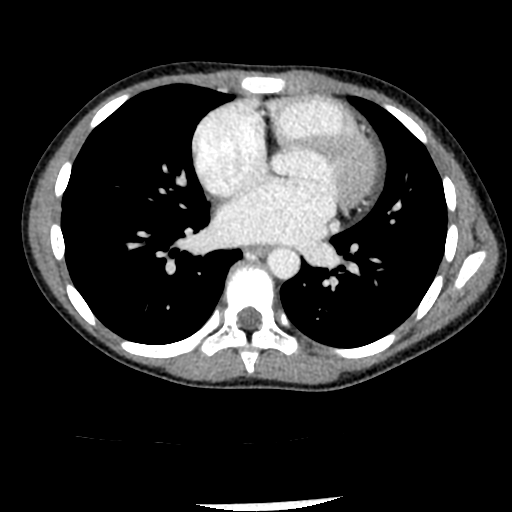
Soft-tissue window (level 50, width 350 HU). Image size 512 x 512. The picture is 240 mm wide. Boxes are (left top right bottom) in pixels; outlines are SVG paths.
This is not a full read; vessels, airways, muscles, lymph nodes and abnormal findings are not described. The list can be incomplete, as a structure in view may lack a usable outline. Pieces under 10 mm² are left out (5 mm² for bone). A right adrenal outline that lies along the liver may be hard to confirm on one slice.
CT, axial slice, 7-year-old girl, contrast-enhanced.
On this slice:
Right lung: outline M173 84L206 88L227 95L228 99L199 119L189 145L191 165L207 203L209 219L197 230L188 225L181 236L164 249L155 250L153 255L163 260V270L172 276L176 272L179 254L193 258L200 256L202 259L218 250H237L241 254L227 268L223 288L211 312L197 329L176 341L141 343L123 337L103 323L74 284L66 262L62 200L72 167L93 130L135 96Z with a hole M182 167L188 178L187 188H178L173 183V176Z with a hole M159 185L176 189L163 196L157 192Z with a hole M137 229L152 234L148 244L125 254V241L141 240L135 234Z; about 64.6 cm² on this slice
Heart: outline M288 93L338 96L365 118L375 132L385 157L382 189L363 217L317 243L301 248L264 243L228 245L216 230L210 201L194 168V132L211 111L227 102L245 96Z; about 53.8 cm² on this slice
Spinal canal: (236 306 261 329)
Esophagus: (246 245 270 258)
Left lung: outline M355 98L382 108L427 151L443 189L445 240L433 278L413 310L384 335L362 345L339 347L305 333L288 316L280 291L304 267L325 269L327 275L320 283L331 292L336 290L342 274L348 272L359 278L362 276L355 257L360 249L359 243L353 241L341 253L332 238L361 222L374 209L386 185L388 156L374 126L352 102Z with a hole M408 169V183L402 197L404 205L398 212L387 216L385 212L401 193L403 175Z with a hole M369 255L382 259L383 265L391 271L375 272L379 265L368 262L365 259Z; about 40.1 cm² on this slice
Skeleton: (50 225 64 259); (55 162 70 195); outline M69 285L77 291L89 308L94 318V322L92 324L80 315L71 302L67 293V287Z; outline M123 95L127 97L120 105L96 125H91L94 116L102 107L113 99Z; outline M216 311L219 315L218 324L202 337L192 349L187 352L171 357L154 358L133 354L122 347V344L124 342L147 345H164L179 342L199 331L209 321Z; outline M243 268L262 270L270 279L273 321L281 331L293 338L297 345L290 354L276 348H264L252 344L253 334L261 329L262 315L251 305L242 308L236 314V326L245 335L244 345L224 347L211 355L202 350L204 342L224 325V312L228 307L229 282L236 272Z; (241 351 257 372); (242 77 283 93); (281 315 287 323); outline M389 335H393L394 337L392 342L383 350L369 356L348 358L344 357L337 351L365 346Z; outline M386 106H392L411 118L420 127L425 135L426 140L422 141L418 138L397 117L390 112Z; outline M438 276H440L442 279V284L439 293L430 308L421 317L418 318L417 311L420 303L432 283Z; (443 178 456 210); (445 225 458 261); outline M477 252L484 253V257L481 263L463 285L457 287L455 283L464 261L469 256Z
Outer skin contour: outline M190 61L342 68L383 80L427 108L451 133L475 169L508 244L506 270L482 311L457 333L416 357L365 381L328 391L214 389L182 385L124 365L81 336L46 299L26 259L21 220L30 178L56 135L99 93L144 70Z